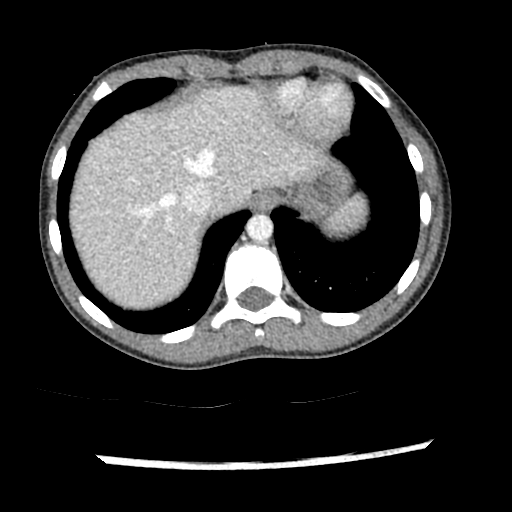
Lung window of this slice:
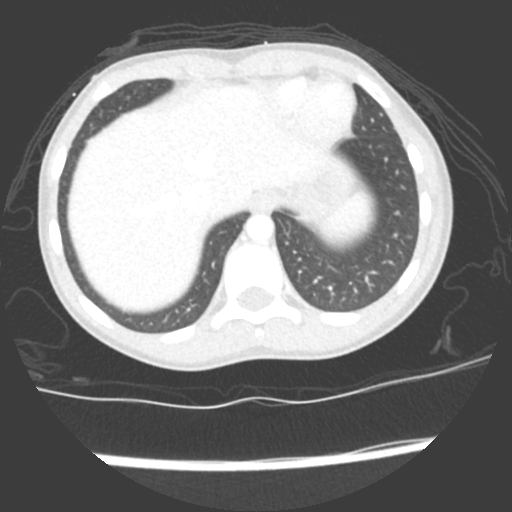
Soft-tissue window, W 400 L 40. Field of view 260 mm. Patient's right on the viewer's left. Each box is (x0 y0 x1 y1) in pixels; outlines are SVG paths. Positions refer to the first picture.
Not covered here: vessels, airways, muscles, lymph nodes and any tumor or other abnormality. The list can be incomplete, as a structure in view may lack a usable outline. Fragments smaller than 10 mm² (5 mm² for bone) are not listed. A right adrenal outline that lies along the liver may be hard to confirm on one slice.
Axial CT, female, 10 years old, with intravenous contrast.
On this slice:
- Spinal canal: outline M250 288H259L262 290L266 299L265 305L263 307L258 309H251L243 304L242 295L247 289Z
- Right lung: outline M153 78L171 80L172 89L142 107L122 113L85 142L67 195V228L81 270L93 289L108 304L123 312L145 313L174 303L188 290L198 272L204 239L215 224L239 212L248 213L243 228L225 254L221 277L205 310L189 325L162 333H144L121 325L82 292L66 261L58 223V183L72 141L86 117L103 98L121 86L134 80Z
- Left lung: outline M354 84L385 111L407 154L419 204L417 240L407 266L378 299L353 311H325L305 300L288 278L276 246L271 214L281 208L290 210L295 219L332 246L343 247L368 231L374 219L372 196L354 170L336 152L338 145L353 135L352 117L356 111Z
- Heart: outline M304 71L333 74L345 81L352 91L349 134L339 136L327 153L286 133L274 118L266 99L265 88L270 82Z
- Esophagus: outline M264 191H274L279 196L280 201L270 211L265 213H256L252 211L249 207V198L253 194Z
- Liver: outline M221 86L261 89L275 124L287 136L309 144L325 158L305 177L284 190L254 191L244 207L217 218L211 210L208 186L202 181L185 186L181 191L185 209L190 214L203 216L208 223L186 286L176 297L155 307L119 305L106 296L90 277L72 234L70 202L84 152L97 136L128 114L174 107L205 90Z
- Spleen: outline M359 191H363L366 194L370 203V215L366 227L360 233L349 239L337 242L327 240L320 233V224L352 195Z
- Stomach: outline M327 161L336 162L346 169L350 178V189L346 198L337 207L324 218L316 221L308 217L297 206L294 200V189Z
- Bones: (49 220 61 253); (51 147 65 179); outline M81 296L91 302L107 317L111 324V327H108L95 320L82 307L79 300Z; (93 82 111 99); (162 326 193 343); outline M241 247L265 248L275 256L282 277L279 297L299 313V321L295 322L284 316L270 317L260 323L233 318L224 321L217 328L212 326V320L228 302L224 279L228 258Z with a hole M250 285L262 287L277 297L267 307L256 312L242 308L234 298Z; (256 329 263 335); outline M323 313H352L358 315L359 317L351 324L345 326H336L325 322L321 317Z; (358 76 388 106); (398 260 418 293); (408 144 423 171); (420 193 431 223)
- Skin surface: outline M265 44H317L344 50L366 63L422 122L439 150L450 188V228L439 269L424 296L406 317L379 337L345 353L318 358L248 359L202 369L164 367L133 357L86 329L65 306L50 277L40 237L42 167L50 143L64 117L90 82L119 62L173 50H231Z